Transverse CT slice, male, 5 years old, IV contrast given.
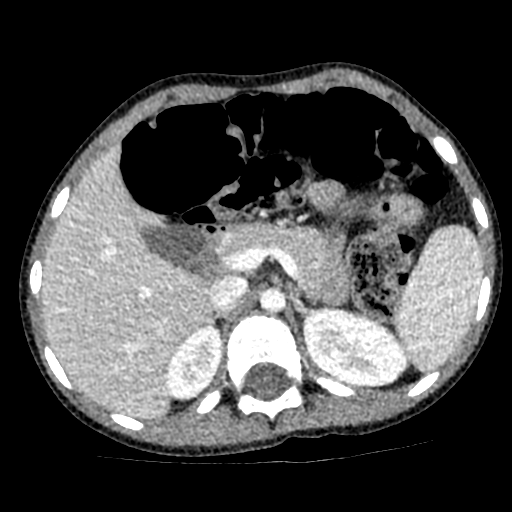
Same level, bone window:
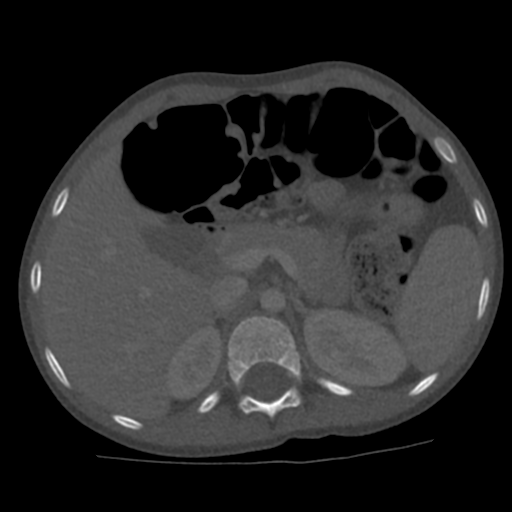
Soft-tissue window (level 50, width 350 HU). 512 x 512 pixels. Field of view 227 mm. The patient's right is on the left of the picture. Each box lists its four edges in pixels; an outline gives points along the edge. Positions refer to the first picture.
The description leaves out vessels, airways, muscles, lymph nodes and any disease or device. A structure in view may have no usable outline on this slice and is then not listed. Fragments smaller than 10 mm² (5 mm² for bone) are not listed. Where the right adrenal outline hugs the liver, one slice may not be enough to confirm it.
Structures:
- Liver: outline (114, 145) (117, 145) (115, 165) (119, 181) (129, 198) (147, 214) (135, 224) (139, 243) (155, 259) (198, 280) (207, 292) (212, 310) (210, 316) (191, 329) (169, 354) (164, 371) (169, 404) (165, 413) (154, 419) (115, 411) (88, 396) (59, 361) (43, 324) (42, 281) (56, 228) (86, 171); about 51.8 cm² on this slice
- Large intestine: outline (335, 85) (357, 86) (382, 96) (425, 135) (444, 164) (450, 180) (449, 189) (438, 202) (429, 205) (403, 188) (383, 180) (348, 181) (319, 177) (309, 184) (305, 203) (297, 209) (259, 213) (239, 221) (187, 223) (170, 215) (148, 211) (122, 183) (118, 170) (122, 137) (133, 124) (163, 108) (222, 100) (253, 89) (301, 92); outline (373, 224) (402, 228) (412, 233) (417, 241) (415, 259) (397, 302) (391, 325) (358, 311) (350, 298) (349, 276) (345, 264) (346, 249) (358, 232); about 74.4 cm² on this slice
- Gallbladder: outline (141, 221) (152, 224) (185, 224) (201, 231) (210, 245) (210, 259) (206, 268) (200, 273) (190, 273) (150, 253) (143, 246) (138, 235) (137, 224); about 5.4 cm² on this slice
- Right kidney: outline (205, 325) (215, 328) (219, 333) (221, 344) (219, 365) (208, 385) (200, 393) (189, 398) (173, 397) (166, 387) (166, 369) (170, 357) (189, 333); about 5.9 cm² on this slice
- Duodenum: outline (228, 223) (236, 223) (237, 226) (228, 232) (217, 243) (215, 252) (219, 260) (220, 269) (209, 284) (205, 283) (200, 279) (200, 276) (210, 266) (213, 256) (213, 248) (210, 239) (202, 230) (202, 227) (205, 224); about 1.6 cm² on this slice
- Right adrenal gland: left=210, top=313, right=219, bottom=325
- Pancreas: outline (256, 224) (296, 230) (316, 242) (322, 252) (322, 285) (321, 297) (318, 301) (312, 300) (302, 289) (297, 280) (297, 264) (288, 253) (277, 246) (257, 244) (228, 255) (218, 253) (219, 244) (230, 232); about 6.3 cm² on this slice
- Spinal canal: left=243, top=363, right=292, bottom=401
- Small intestine: outline (324, 179) (340, 182) (345, 188) (344, 196) (334, 209) (334, 215) (340, 222) (349, 223) (349, 232) (343, 251) (348, 301) (342, 306) (330, 305) (323, 301) (324, 250) (310, 234) (295, 227) (298, 224) (322, 217) (309, 199) (308, 189) (314, 182); about 6.8 cm² on this slice
- Left kidney: outline (320, 307) (354, 312) (385, 327) (399, 342) (406, 356) (406, 365) (400, 376) (385, 385) (361, 386) (337, 379) (319, 368) (308, 353) (303, 323) (311, 310); about 12.1 cm² on this slice
- Stomach: left=336, top=190, right=425, bottom=227; about 4.7 cm² on this slice
- Spleen: outline (446, 224) (467, 227) (479, 241) (483, 264) (479, 295) (469, 327) (450, 356) (437, 368) (421, 372) (398, 335) (398, 305) (429, 236); about 17.7 cm² on this slice
- Skeleton: left=30, top=261, right=42, bottom=293; left=44, top=347, right=70, bottom=387; left=51, top=187, right=68, bottom=217; left=112, top=414, right=142, bottom=430; left=197, top=391, right=219, bottom=413; outline (252, 316) (272, 317) (288, 328) (295, 344) (295, 350) (299, 354) (301, 374) (299, 379) (289, 375) (284, 367) (276, 363) (259, 361) (246, 371) (238, 386) (234, 383) (227, 367) (228, 342) (240, 322); outline (292, 387) (295, 387) (297, 390) (301, 400) (300, 404) (295, 407) (283, 408) (272, 417) (261, 411) (252, 411) (246, 414) (238, 405) (240, 399) (246, 395) (249, 395) (261, 401) (270, 402) (277, 399); left=317, top=377, right=353, bottom=396; left=408, top=372, right=438, bottom=396; left=433, top=137, right=456, bottom=163; left=472, top=198, right=487, bottom=227; left=476, top=277, right=490, bottom=319
- Outer skin contour: outline (326, 62) (361, 66) (401, 87) (457, 139) (487, 188) (501, 238) (501, 287) (491, 326) (472, 363) (457, 382) (430, 406) (400, 423) (366, 434) (295, 439) (268, 449) (236, 455) (176, 457) (139, 451) (92, 429) (61, 403) (46, 382) (28, 345) (20, 312) (19, 282) (24, 249) (52, 183) (74, 152) (107, 116) (133, 94) (156, 81) (187, 73) (260, 75)